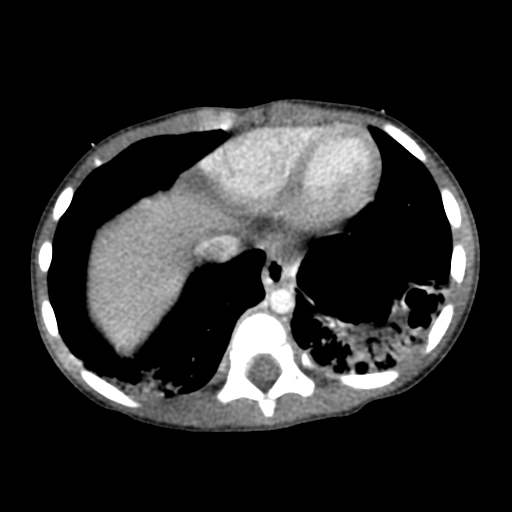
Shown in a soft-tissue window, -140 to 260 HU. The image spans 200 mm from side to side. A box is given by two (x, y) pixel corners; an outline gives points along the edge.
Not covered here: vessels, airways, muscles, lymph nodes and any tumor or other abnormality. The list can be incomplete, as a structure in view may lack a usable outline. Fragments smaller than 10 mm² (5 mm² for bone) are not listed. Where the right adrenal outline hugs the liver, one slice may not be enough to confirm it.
Transverse CT slice, boy under 2 years old, with intravenous and oral contrast.
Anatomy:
| Structure | Location |
|---|---|
| Right lung | outline (215, 130) (222, 132) (221, 137) (203, 149) (167, 187) (159, 187) (138, 197) (93, 230) (83, 274) (85, 318) (117, 361) (134, 363) (142, 357) (180, 302) (188, 281) (199, 270) (226, 264) (247, 252) (260, 251) (264, 255) (259, 270) (263, 296) (238, 315) (215, 370) (196, 389) (185, 391) (184, 384) (177, 383) (174, 377) (166, 379) (159, 376) (163, 366) (158, 363) (145, 365) (123, 376) (100, 374) (70, 349) (60, 332) (50, 300) (48, 273) (60, 219) (82, 183) (97, 168) (133, 144) (156, 136) (181, 136); 31.7 cm² |
| Liver | outline (172, 187) (237, 216) (242, 225) (241, 244) (225, 260) (196, 259) (187, 270) (173, 301) (137, 347) (124, 356) (94, 318) (90, 308) (88, 276) (94, 239) (97, 232) (111, 221) (143, 200) (168, 193); 22.2 cm² |
| Heart | outline (333, 124) (358, 126) (369, 132) (379, 155) (379, 177) (372, 198) (363, 207) (314, 234) (301, 233) (273, 217) (242, 213) (214, 187) (197, 165) (227, 140) (254, 128) (270, 125) (326, 127); 22.6 cm² |
| Spinal canal | (246, 355)-(280, 389) |
| Esophagus | (263, 257)-(284, 289) |
| Left lung | outline (371, 128) (381, 130) (402, 146) (433, 179) (451, 234) (449, 271) (441, 283) (407, 281) (402, 294) (389, 299) (389, 310) (382, 321) (369, 319) (355, 323) (317, 311) (313, 316) (330, 332) (329, 338) (321, 341) (325, 344) (334, 340) (343, 349) (342, 355) (322, 363) (314, 357) (312, 348) (302, 347) (292, 333) (296, 298) (301, 291) (298, 272) (305, 258) (321, 244) (334, 238) (349, 237) (360, 213) (373, 202) (382, 176) (382, 156); (406, 289)-(436, 326); 28.0 cm² |
| Bones | (38, 242)-(51, 271); (42, 301)-(57, 336); (53, 188)-(72, 219); outline (83, 370) (93, 374) (113, 386) (128, 397) (136, 405) (125, 405) (106, 397) (94, 389) (82, 377) (81, 373); outline (257, 313) (272, 316) (281, 324) (285, 331) (285, 340) (292, 350) (294, 363) (313, 383) (313, 390) (309, 395) (286, 392) (276, 397) (270, 416) (264, 414) (257, 400) (239, 397) (223, 402) (218, 397) (227, 382) (231, 365) (229, 353) (234, 334) (244, 319) with a hole (258, 353) (271, 354) (282, 369) (266, 398) (245, 377) (248, 363); (341, 371)-(397, 389); outline (387, 125) (397, 128) (409, 137) (422, 151) (425, 158) (423, 160) (420, 159) (394, 138) (385, 129); (426, 305)-(452, 351); (442, 190)-(461, 227); (451, 245)-(466, 282) |
| Skin surface | outline (283, 99) (347, 103) (377, 111) (415, 135) (451, 174) (468, 204) (479, 245) (475, 295) (457, 339) (442, 360) (408, 389) (346, 415) (280, 429) (185, 431) (145, 423) (96, 403) (62, 371) (44, 340) (38, 321) (32, 273) (33, 247) (52, 198) (92, 149) (119, 132) (187, 109) (238, 107) |